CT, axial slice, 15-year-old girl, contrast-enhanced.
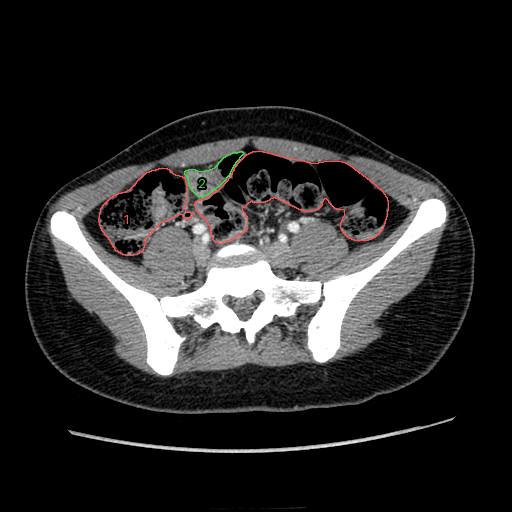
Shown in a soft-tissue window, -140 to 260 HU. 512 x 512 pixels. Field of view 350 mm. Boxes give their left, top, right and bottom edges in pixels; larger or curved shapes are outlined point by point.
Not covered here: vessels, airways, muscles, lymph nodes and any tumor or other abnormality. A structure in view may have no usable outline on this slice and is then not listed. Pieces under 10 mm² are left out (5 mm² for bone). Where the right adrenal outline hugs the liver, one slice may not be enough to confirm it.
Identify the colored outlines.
1: large intestine
2: small intestine
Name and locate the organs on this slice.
Small intestine: outline (239, 151) (242, 151) (243, 154) (235, 163) (226, 179) (218, 187) (202, 197) (198, 196) (191, 190) (188, 180) (184, 174) (185, 170) (195, 169) (198, 171) (204, 171) (211, 169) (226, 155) (232, 152)
Large intestine: outline (158, 168) (167, 168) (185, 178) (187, 202) (184, 208) (191, 212) (192, 216) (186, 219) (179, 214) (170, 220) (162, 221) (148, 235) (141, 252) (133, 255) (122, 254) (114, 249) (100, 228) (100, 208) (113, 195) (128, 190) (143, 174); outline (252, 151) (311, 163) (342, 161) (349, 164) (387, 197) (388, 210) (383, 228) (371, 239) (354, 240) (340, 228) (344, 210) (334, 208) (325, 198) (318, 209) (305, 211) (274, 197) (265, 202) (249, 202) (242, 208) (247, 216) (247, 229) (228, 241) (215, 242) (209, 225) (194, 203) (217, 190) (237, 163)
Bones: outline (428, 199) (442, 202) (445, 220) (404, 248) (354, 296) (342, 320) (339, 347) (322, 362) (314, 358) (308, 347) (308, 326) (325, 299) (322, 291) (317, 301) (300, 302) (291, 315) (274, 314) (254, 334) (252, 342) (247, 340) (242, 327) (232, 333) (222, 329) (218, 322) (203, 328) (194, 319) (194, 312) (184, 316) (167, 315) (174, 331) (184, 339) (179, 345) (171, 373) (160, 374) (147, 362) (143, 326) (129, 301) (92, 263) (51, 232) (51, 219) (56, 212) (72, 215) (99, 259) (126, 283) (152, 294) (158, 301) (165, 296) (194, 292) (206, 282) (213, 267) (239, 267) (259, 260) (266, 261) (272, 273) (281, 279) (318, 281) (322, 291) (324, 282) (361, 271) (379, 259) (402, 236) (420, 205) with a hole (256, 289) (261, 290) (265, 298) (245, 322) (239, 320) (222, 301) (225, 294) (243, 297); left=217, top=243, right=254, bottom=257
Skin surface: outline (246, 106) (288, 106) (327, 116) (426, 170) (448, 189) (465, 214) (475, 251) (471, 299) (451, 345) (432, 370) (415, 383) (358, 405) (338, 408) (290, 413) (171, 415) (122, 405) (76, 385) (63, 376) (42, 352) (26, 309) (26, 258) (32, 233) (44, 206) (65, 184) (170, 122) (207, 110)